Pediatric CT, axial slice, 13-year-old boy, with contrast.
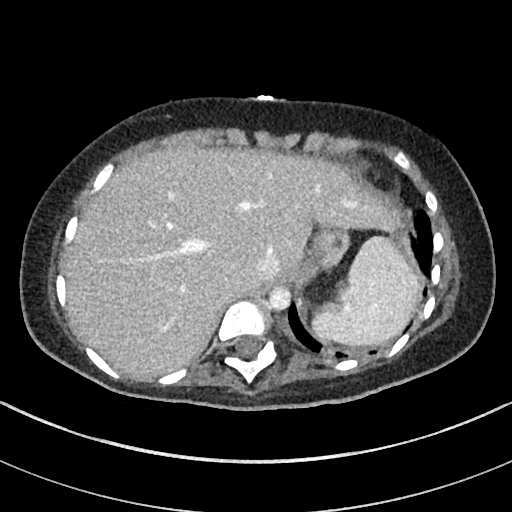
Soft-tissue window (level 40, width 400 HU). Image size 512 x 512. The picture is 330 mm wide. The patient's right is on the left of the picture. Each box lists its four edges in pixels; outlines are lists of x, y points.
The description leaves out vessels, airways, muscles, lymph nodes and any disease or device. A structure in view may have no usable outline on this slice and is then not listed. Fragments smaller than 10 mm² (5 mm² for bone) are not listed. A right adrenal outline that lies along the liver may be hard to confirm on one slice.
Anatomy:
| Structure | Location |
|---|---|
| Liver | outline (176, 147) (269, 152) (332, 165) (382, 200) (395, 216) (397, 226) (388, 230) (316, 223) (296, 267) (282, 269) (278, 256) (272, 251) (258, 260) (255, 271) (259, 285) (225, 299) (203, 346) (190, 360) (161, 374) (124, 370) (101, 356) (74, 327) (66, 294) (65, 263) (84, 211) (111, 176) (142, 154); 181.6 cm² |
| Spinal canal | outline (245, 335) (251, 335) (256, 337) (261, 344) (260, 349) (255, 354) (248, 357) (239, 355) (234, 349) (234, 344) (236, 340) |
| Left lung | outline (291, 307) (295, 308) (301, 324) (317, 342) (317, 349) (314, 350) (306, 346) (295, 335) (290, 326) (288, 317) (288, 312); outline (420, 212) (423, 212) (429, 219) (432, 236) (431, 260) (428, 270) (426, 272) (422, 270) (420, 267) (412, 249) (411, 243) (412, 238) (416, 234) (414, 221) (417, 214); 6.1 cm² |
| Stomach | outline (326, 226) (333, 226) (343, 229) (347, 233) (349, 239) (347, 247) (340, 259) (331, 267) (321, 268) (311, 263) (309, 258) (309, 246) (317, 230); 5.6 cm² |
| Spleen | outline (374, 236) (386, 238) (397, 249) (417, 281) (417, 297) (408, 321) (393, 336) (369, 345) (349, 345) (319, 336) (311, 326) (314, 314) (339, 306) (340, 294) (348, 285) (352, 263) (363, 245); 30.1 cm² |
| Heart | outline (357, 156) (370, 158) (390, 169) (399, 180) (398, 192) (393, 197) (387, 197) (378, 193) (357, 179) (343, 165) (343, 162) (346, 159); 5.8 cm² |
| Bones | left=56, top=276, right=65, bottom=304; left=66, top=218, right=77, bottom=240; outline (87, 348) (95, 352) (117, 375) (117, 377) (110, 375) (97, 366) (87, 354); left=94, top=165, right=112, bottom=189; left=159, top=369, right=185, bottom=384; outline (240, 302) (248, 302) (256, 307) (262, 317) (263, 330) (259, 334) (241, 333) (222, 340) (219, 336) (219, 331) (224, 317) (231, 306); outline (270, 341) (273, 345) (273, 350) (275, 352) (273, 360) (259, 370) (249, 382) (235, 367) (225, 362) (225, 359) (228, 357) (237, 358) (243, 362) (255, 361) (260, 351); left=336, top=360, right=357, bottom=370; left=389, top=334, right=408, bottom=355; left=395, top=153, right=407, bottom=167; left=423, top=297, right=434, bottom=317; left=426, top=192, right=436, bottom=210; left=432, top=265, right=439, bottom=283; left=434, top=233, right=443, bottom=251 |
| Skin surface | outline (200, 96) (271, 96) (359, 104) (404, 116) (434, 135) (454, 157) (473, 187) (493, 244) (493, 303) (475, 342) (441, 369) (363, 399) (335, 405) (249, 413) (119, 395) (85, 379) (46, 354) (30, 335) (20, 302) (24, 237) (40, 198) (59, 172) (84, 147) (118, 122) (157, 104) |